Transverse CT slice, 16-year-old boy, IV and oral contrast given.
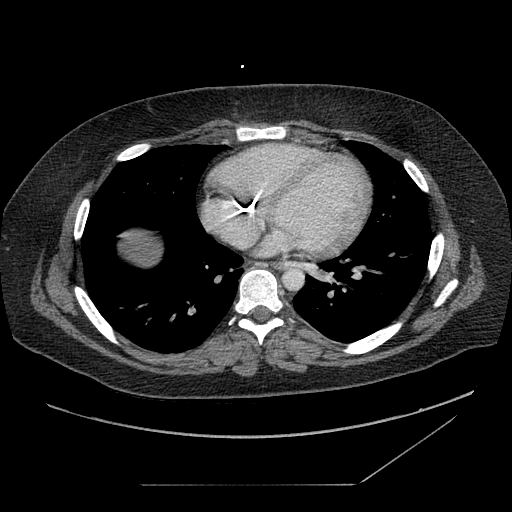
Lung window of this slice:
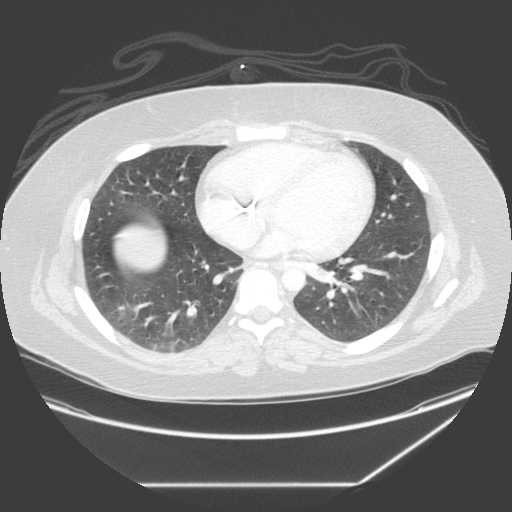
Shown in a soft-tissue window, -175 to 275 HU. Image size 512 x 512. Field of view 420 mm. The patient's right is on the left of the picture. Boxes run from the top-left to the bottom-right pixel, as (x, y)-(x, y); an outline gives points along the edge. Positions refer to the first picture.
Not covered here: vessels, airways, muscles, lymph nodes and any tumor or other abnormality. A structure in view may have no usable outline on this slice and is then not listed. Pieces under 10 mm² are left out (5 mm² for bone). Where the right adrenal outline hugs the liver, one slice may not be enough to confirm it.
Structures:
- Vertebral canal: (253, 306)-(269, 321)
- Right lung: outline (185, 144) (223, 147) (207, 163) (199, 178) (195, 210) (205, 232) (242, 258) (242, 271) (229, 309) (206, 338) (194, 347) (164, 353) (133, 342) (116, 330) (98, 310) (86, 287) (81, 239) (92, 198) (120, 162) (137, 158) (154, 148) with a hole (130, 225) (159, 229) (164, 235) (166, 252) (156, 268) (141, 271) (116, 257) (115, 236) with a hole (218, 274) (223, 275) (222, 280) (215, 284) (213, 278) with a hole (191, 305) (196, 308) (196, 313) (189, 316) (187, 308); area 146.6 cm²
- Left lung: outline (349, 141) (369, 144) (403, 167) (425, 198) (431, 242) (423, 277) (399, 314) (359, 339) (338, 341) (309, 323) (295, 309) (293, 300) (309, 276) (339, 286) (344, 293) (350, 287) (339, 281) (333, 271) (321, 266) (334, 258) (338, 258) (341, 264) (351, 260) (341, 256) (364, 228) (374, 204) (372, 175) (345, 144) with a hole (392, 251) (396, 254) (389, 258) (387, 255) with a hole (362, 263) (382, 273) (364, 272) (360, 280) (353, 280) (349, 270) with a hole (330, 289) (334, 290) (332, 298) (326, 296); area 90.5 cm²
- Heart: outline (256, 141) (296, 141) (334, 146) (350, 151) (360, 160) (371, 185) (371, 208) (360, 232) (344, 251) (322, 261) (249, 258) (233, 252) (208, 234) (196, 207) (197, 189) (204, 168) (218, 154); area 119.6 cm²
- Esophagus: (272, 261)-(283, 269)
- Liver: (116, 227)-(164, 268); area 10.4 cm²
- Bone: outline (85, 200) (88, 202) (89, 205) (87, 216) (81, 234) (78, 237) (76, 237) (74, 235) (76, 216) (81, 204); outline (77, 288) (81, 289) (85, 293) (99, 314) (109, 325) (114, 341) (106, 337) (87, 316) (76, 296); outline (140, 144) (147, 145) (147, 148) (142, 153) (129, 159) (118, 158) (120, 154) (128, 148); (236, 270)-(281, 313); (237, 126)-(285, 139); outline (275, 318) (280, 319) (283, 322) (280, 325) (272, 328) (263, 337) (261, 342) (258, 340) (257, 336) (251, 330) (241, 327) (239, 325) (239, 322) (243, 319) (249, 320) (255, 325) (262, 325); outline (395, 324) (399, 325) (399, 328) (396, 332) (388, 339) (372, 349) (362, 353) (349, 353) (346, 351) (353, 343) (379, 330) (382, 330); outline (406, 161) (412, 163) (421, 173) (427, 185) (426, 190) (421, 188) (407, 171) (404, 166) (404, 163); (428, 235)-(443, 274); outline (453, 280) (456, 281) (455, 286) (443, 301) (437, 305) (436, 301) (443, 290)
- Body surface (skin): outline (249, 84) (339, 84) (390, 92) (434, 109) (467, 140) (497, 181) (510, 221) (510, 290) (499, 332) (490, 345) (418, 373) (344, 389) (263, 398) (246, 396) (239, 399) (165, 401) (109, 389) (17, 341) (1, 289) (1, 221) (8, 201) (43, 154) (75, 127) (118, 106) (181, 90)